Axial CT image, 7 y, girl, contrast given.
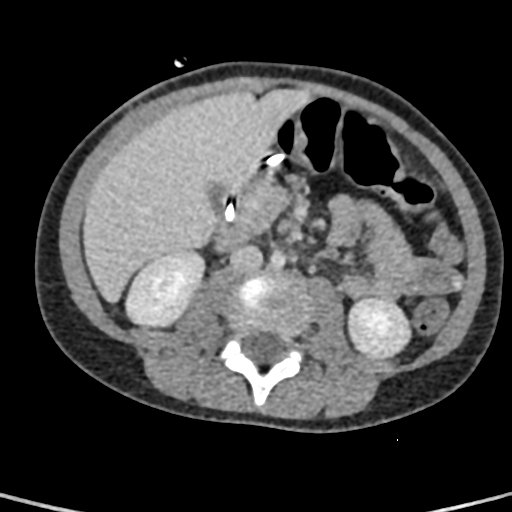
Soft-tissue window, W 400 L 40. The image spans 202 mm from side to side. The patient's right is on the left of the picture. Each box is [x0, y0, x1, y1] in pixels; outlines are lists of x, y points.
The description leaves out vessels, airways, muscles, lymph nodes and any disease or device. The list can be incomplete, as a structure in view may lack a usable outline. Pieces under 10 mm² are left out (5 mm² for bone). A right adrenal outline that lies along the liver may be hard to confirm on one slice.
On this slice:
[{"structure": "liver", "location": ["outline 277,90 303,90 310,95 280,122 269,145 240,179 233,183 213,180 204,186 205,198 215,221 210,239 201,246 177,249 148,259 131,273 114,302 106,300 88,265 84,226 91,192 110,160 138,133 186,105 229,93 247,93 258,100"], "area": "area 34.8 cm²"},
{"structure": "gallbladder", "location": ["[206, 182, 224, 211]"]},
{"structure": "duodenum", "location": ["outline 271,151 280,151 285,154 285,161 283,165 255,186 246,195 239,205 239,216 236,227 232,231 227,232 222,227 221,217 226,197 257,161 264,154"], "area": "area 2.6 cm²"},
{"structure": "small bowel", "location": ["outline 272,177 281,186 295,181 300,184 300,188 291,203 268,227 257,233 246,243 226,251 216,250 213,245 213,237 217,225 219,224 227,234 234,232 240,223 242,204 245,199 257,186", "outline 340,194 354,199 370,199 381,205 405,237 413,255 433,258 453,267 461,274 463,286 440,295 404,293 394,301 380,296 355,299 346,294 342,290 344,278 357,275 371,280 374,266 368,259 369,235 365,224 349,245 331,246 325,241 331,226 329,203"], "area": "area 15.8 cm²"},
{"structure": "large bowel", "location": ["outline 319,95 331,96 344,106 356,108 384,125 404,167 427,179 435,188 435,201 441,217 463,247 460,261 449,263 428,248 435,225 423,222 424,211 414,215 405,213 395,201 349,182 338,167 326,174 313,173 276,146 276,134 282,123", "[412, 297, 449, 335]"], "area": "area 18.4 cm²"},
{"structure": "right kidney", "location": ["outline 179,251 195,252 205,263 201,278 187,306 174,322 166,326 133,321 126,311 126,301 134,278 152,261"], "area": "area 6.6 cm²"},
{"structure": "left kidney", "location": ["outline 366,298 380,298 391,302 402,312 409,325 409,339 399,351 388,357 373,358 363,354 357,349 350,337 348,331 350,310 357,302"], "area": "area 4.7 cm²"},
{"structure": "bone", "location": ["outline 231,341 235,341 239,345 240,352 253,364 256,372 262,377 265,376 276,364 288,358 292,352 297,352 300,356 298,361 299,369 292,376 284,377 275,383 269,390 263,403 258,405 255,402 254,391 250,381 241,372 230,369 225,363 226,359 222,357 222,353", "[242, 278, 267, 306]"]},
{"structure": "body surface (skin)", "location": ["outline 238,60 323,66 382,84 426,116 461,153 481,181 493,205 503,242 505,265 501,305 493,336 481,360 466,380 440,401 394,421 339,433 300,433 206,421 145,405 107,387 69,359 52,338 38,305 34,250 44,201 64,161 99,122 139,92 193,68"]}]